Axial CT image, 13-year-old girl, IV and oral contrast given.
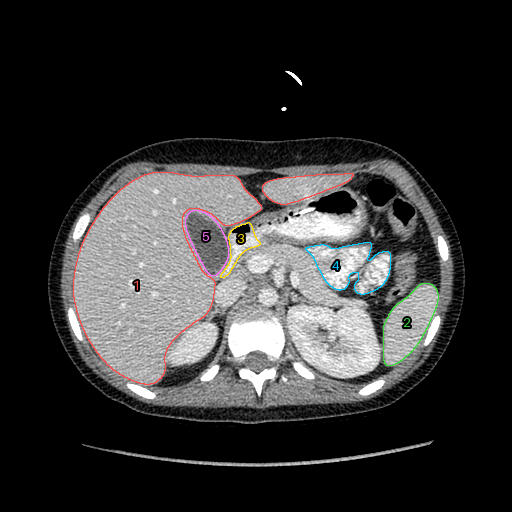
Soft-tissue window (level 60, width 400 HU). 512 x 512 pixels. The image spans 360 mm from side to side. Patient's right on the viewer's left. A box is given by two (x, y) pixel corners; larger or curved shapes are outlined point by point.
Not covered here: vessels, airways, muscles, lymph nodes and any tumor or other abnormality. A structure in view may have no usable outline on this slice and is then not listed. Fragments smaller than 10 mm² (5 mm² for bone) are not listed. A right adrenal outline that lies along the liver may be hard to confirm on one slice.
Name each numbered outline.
1: liver
2: spleen
3: duodenum
4: small intestine
5: gallbladder
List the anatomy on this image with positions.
- Liver: outline (152, 172) (192, 176) (234, 175) (261, 209) (231, 225) (222, 224) (198, 208) (190, 208) (183, 214) (182, 226) (189, 246) (201, 269) (215, 282) (213, 300) (207, 313) (169, 345) (161, 378) (144, 384) (119, 374) (96, 352) (78, 318) (73, 278) (82, 242) (102, 208) (129, 182); outline (344, 173) (352, 173) (353, 175) (351, 179) (340, 185) (287, 204) (280, 204) (272, 201) (262, 191) (262, 185) (265, 182) (277, 178)
- Right kidney: (167, 322)-(218, 367)
- Gallbladder: (185, 210)-(228, 275)
- Right adrenal gland: (207, 308)-(223, 320)
- Duodenum: outline (247, 222) (251, 224) (254, 234) (260, 242) (260, 244) (245, 250) (239, 256) (230, 272) (224, 277) (220, 277) (221, 273) (228, 264) (231, 256) (228, 235) (233, 228)
- Spinal canal: (245, 351)-(267, 370)
- Stomach: outline (338, 188) (353, 191) (365, 205) (366, 224) (356, 237) (342, 242) (295, 243) (264, 241) (257, 235) (254, 220) (258, 215) (310, 200)
- Pancreas: outline (275, 243) (295, 246) (306, 252) (325, 284) (335, 294) (348, 299) (360, 300) (363, 302) (364, 306) (333, 306) (314, 301) (307, 297) (300, 290) (298, 274) (292, 267) (280, 263) (270, 255) (258, 251) (259, 248) (263, 246)
- Left kidney: outline (297, 305) (316, 305) (334, 312) (341, 308) (365, 310) (379, 347) (380, 356) (376, 366) (360, 375) (337, 377) (308, 363) (297, 351) (287, 328) (288, 310)
- Left adrenal gland: (291, 294)-(305, 301)
- Small intestine: outline (363, 242) (371, 243) (368, 260) (378, 252) (388, 251) (390, 253) (390, 269) (386, 280) (377, 289) (364, 294) (357, 293) (354, 289) (354, 284) (358, 279) (357, 272) (349, 275) (349, 282) (344, 289) (339, 290) (330, 286) (323, 278) (313, 257) (305, 249) (320, 244) (338, 248)
- Large intestine: outline (373, 178) (380, 178) (391, 184) (416, 208) (417, 222) (412, 234) (408, 237) (403, 238) (396, 235) (384, 214) (377, 211) (368, 199) (366, 185); (386, 250)-(416, 301)
- Spleen: outline (421, 283) (432, 284) (437, 290) (438, 299) (433, 315) (413, 350) (399, 362) (386, 365) (383, 360) (384, 322) (392, 308)
- Bones: outline (70, 309) (73, 310) (78, 321) (82, 336) (80, 340) (75, 335) (70, 324) (68, 317) (68, 310); outline (84, 215) (89, 216) (89, 221) (82, 234) (74, 239) (73, 233) (76, 224); outline (129, 383) (139, 385) (153, 392) (155, 394) (154, 397) (145, 398) (133, 392) (127, 386); (201, 365)-(218, 381); (227, 321)-(284, 359); outline (272, 368) (275, 370) (276, 374) (272, 379) (266, 379) (263, 382) (261, 392) (259, 394) (256, 391) (253, 384) (248, 379) (242, 378) (239, 374) (240, 370) (242, 369) (249, 369) (254, 373) (258, 374) (265, 369) (269, 370); (294, 362)-(314, 379); outline (380, 379) (383, 380) (384, 383) (380, 388) (374, 392) (367, 395) (362, 395) (359, 392) (368, 384); outline (436, 316) (439, 317) (440, 323) (431, 340) (425, 345) (424, 341) (428, 329) (431, 325) (432, 320); (437, 236)-(448, 260)
- Skin surface: outline (325, 137) (367, 140) (401, 155) (432, 188) (453, 223) (463, 256) (463, 299) (451, 338) (428, 374) (402, 397) (380, 409) (325, 419) (273, 420) (267, 423) (216, 423) (147, 415) (110, 399) (91, 384) (66, 352) (56, 331) (48, 299) (48, 270) (56, 236) (68, 210) (91, 181) (126, 154) (165, 140)